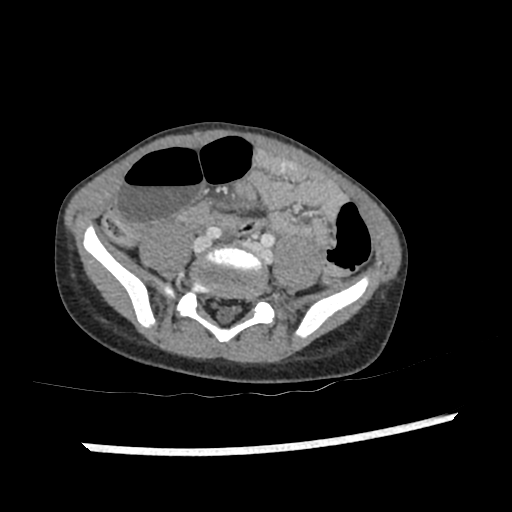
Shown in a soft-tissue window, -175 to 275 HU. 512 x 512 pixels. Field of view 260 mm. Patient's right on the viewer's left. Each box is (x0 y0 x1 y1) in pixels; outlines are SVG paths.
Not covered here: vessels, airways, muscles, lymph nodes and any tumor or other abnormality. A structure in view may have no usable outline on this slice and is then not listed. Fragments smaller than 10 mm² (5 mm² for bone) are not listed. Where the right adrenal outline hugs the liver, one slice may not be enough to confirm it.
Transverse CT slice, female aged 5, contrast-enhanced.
Anatomy:
Large bowel: outline M110 205L113 206L116 216L121 221L138 232L139 241L135 246L131 248L123 247L111 240L104 232L101 224V217L103 212Z; outline M250 218H264L267 220V222L261 228L240 237L231 236L227 233V231L230 228Z; outline M351 199L356 202L358 210L369 228L372 254L364 266L350 275L342 277L339 284L327 285L321 280L325 250L334 242L338 208Z. Small bowel at outline M226 133L245 136L268 152L315 167L343 189L349 198L335 210L331 245L321 250L304 237L270 231L266 228L269 220L264 216L247 217L225 230L212 225L195 231L171 218L150 225L132 226L116 213V190L125 171L137 157L166 145L198 146Z. Bone: outline M90 226L93 228L97 238L107 252L144 285L154 319V322L149 326L146 327L138 321L132 300L127 290L116 277L84 247V234Z; (166 288 172 294); outline M189 292L193 293L196 297V313L201 318L221 330H229L252 318L255 313V307L259 302L262 301L267 303L271 307L274 314L272 320L269 323H255L240 330L227 341H220L208 328L196 319L187 315H182L180 313L177 308L178 303L182 297Z; (194 284 205 290); (208 248 260 268); outline M363 278L367 279V285L362 294L357 299L336 310L328 316L316 329L306 336L302 337L296 333L307 312L315 303L321 299L347 289Z. The body surface (skin) is at outline M196 123L261 128L287 136L341 169L372 193L392 214L406 245L405 281L391 333L380 354L367 367L347 377L299 384L248 385L216 381L150 367L122 357L91 338L71 317L60 296L54 260L57 219L66 196L86 177L148 139L167 130Z.